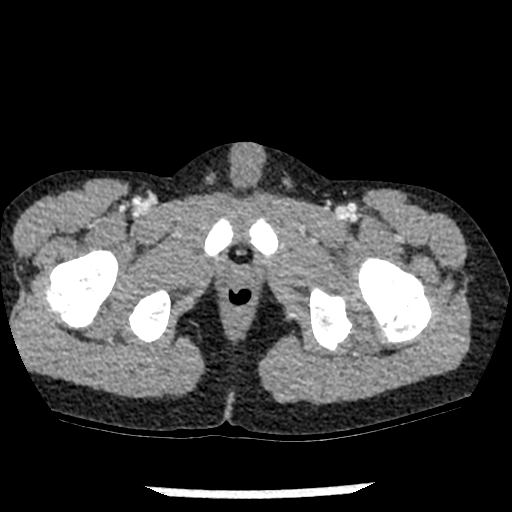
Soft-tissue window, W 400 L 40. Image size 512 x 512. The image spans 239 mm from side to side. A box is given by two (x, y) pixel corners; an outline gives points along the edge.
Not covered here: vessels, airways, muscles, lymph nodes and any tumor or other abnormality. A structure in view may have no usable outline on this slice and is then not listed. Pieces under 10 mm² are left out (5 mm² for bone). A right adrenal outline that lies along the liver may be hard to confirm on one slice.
Axial CT, 7-year-old boy, contrast-enhanced.
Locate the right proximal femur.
Outline (96, 251) (109, 252) (116, 260) (116, 274) (110, 290) (87, 324) (75, 327) (59, 323) (50, 315) (45, 302) (45, 291) (50, 274) (57, 265).
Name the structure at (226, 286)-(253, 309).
Rectum.
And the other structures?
- Prostate: (228, 265)-(252, 284)
- Left proximal femur: outline (369, 258) (388, 262) (402, 272) (412, 275) (421, 284) (430, 316) (425, 326) (412, 337) (393, 343) (384, 343) (377, 339) (377, 318) (364, 299) (360, 286) (360, 270)
- Other bones: (129, 291)-(169, 341); (204, 220)-(232, 255); (250, 220)-(277, 254); (310, 289)-(351, 349)
- Outer skin contour: outline (235, 142) (252, 142) (274, 148) (331, 178) (424, 187) (444, 195) (466, 211) (486, 237) (510, 279) (510, 301) (495, 343) (468, 393) (451, 403) (406, 417) (315, 435) (272, 435) (228, 426) (181, 431) (128, 429) (66, 415) (46, 400) (24, 363) (1, 302) (3, 211) (28, 187) (53, 174) (83, 169) (166, 174) (208, 150)